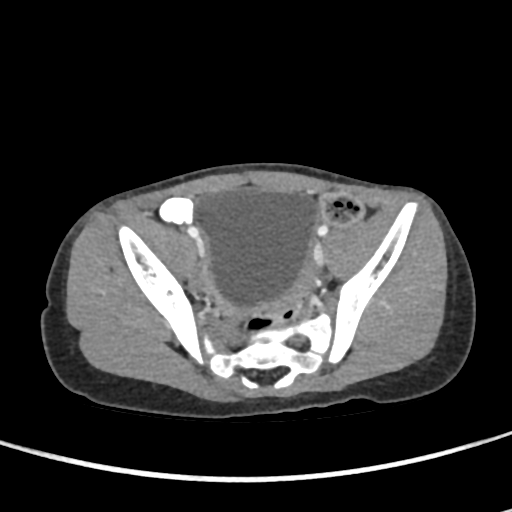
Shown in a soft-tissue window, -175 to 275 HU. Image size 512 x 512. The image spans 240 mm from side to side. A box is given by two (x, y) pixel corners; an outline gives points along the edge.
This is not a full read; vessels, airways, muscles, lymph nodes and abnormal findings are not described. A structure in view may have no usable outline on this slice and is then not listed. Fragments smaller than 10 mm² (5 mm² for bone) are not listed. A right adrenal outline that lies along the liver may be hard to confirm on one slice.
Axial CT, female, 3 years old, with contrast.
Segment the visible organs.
[{"structure": "small bowel", "location": ["(159, 197)-(192, 225)"]},
{"structure": "gonad", "location": ["(189, 274)-(205, 291)"]},
{"structure": "bladder", "location": ["outline (244, 187) (300, 192) (311, 197) (319, 208) (315, 237) (294, 289) (280, 299) (252, 307) (228, 303) (215, 288) (204, 238) (194, 219) (194, 207) (202, 193)"]},
{"structure": "uterus with cervix", "location": ["(219, 302)-(242, 322)"]},
{"structure": "rectum", "location": ["outline (289, 299) (298, 300) (301, 304) (301, 311) (294, 321) (279, 328) (265, 328) (252, 334) (246, 334) (243, 331) (243, 326) (249, 318) (276, 304)"]},
{"structure": "large bowel", "location": ["outline (310, 256) (312, 257) (314, 265) (314, 279) (305, 303) (303, 303) (300, 299) (291, 296) (302, 280)", "(319, 190)-(365, 227)"]},
{"structure": "bone", "location": ["outline (123, 226) (128, 227) (140, 238) (180, 285) (192, 310) (202, 363) (184, 347) (168, 321) (148, 299) (132, 275) (119, 238) (119, 231)", "outline (323, 313) (329, 318) (331, 334) (326, 350) (320, 354) (321, 361) (314, 371) (297, 374) (287, 386) (278, 388) (274, 386) (291, 371) (287, 365) (268, 368) (239, 365) (227, 378) (215, 373) (210, 366) (214, 355) (237, 354) (252, 345) (256, 341) (253, 337) (261, 332) (292, 328) (305, 321) (314, 320) with a hole (296, 331) (309, 337) (312, 345) (311, 352) (300, 353) (281, 343)", "outline (409, 202) (414, 202) (416, 208) (402, 250) (366, 304) (348, 348) (338, 361) (331, 362) (329, 356) (334, 341) (337, 306) (342, 286) (373, 256) (398, 214)"]},
{"structure": "body surface (skin)", "location": ["outline (249, 162) (299, 164) (361, 180) (406, 186) (424, 193) (438, 205) (466, 256) (475, 294) (471, 346) (462, 366) (446, 385) (428, 397) (401, 404) (353, 401) (294, 413) (193, 421) (106, 409) (62, 384) (44, 351) (41, 317) (52, 262) (75, 222) (98, 202) (125, 190) (202, 168)"]}]